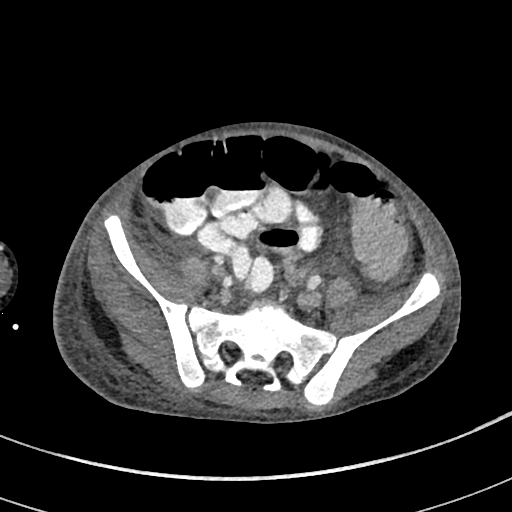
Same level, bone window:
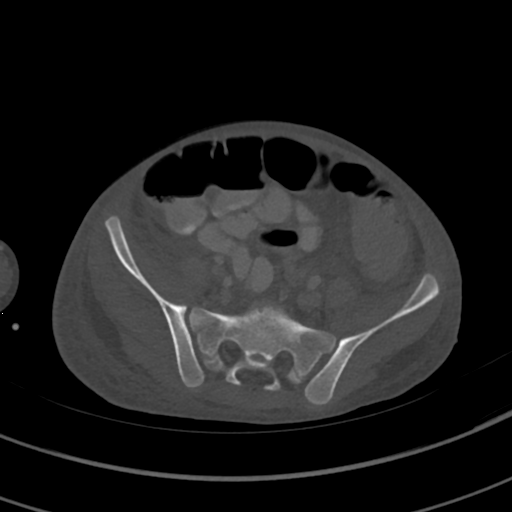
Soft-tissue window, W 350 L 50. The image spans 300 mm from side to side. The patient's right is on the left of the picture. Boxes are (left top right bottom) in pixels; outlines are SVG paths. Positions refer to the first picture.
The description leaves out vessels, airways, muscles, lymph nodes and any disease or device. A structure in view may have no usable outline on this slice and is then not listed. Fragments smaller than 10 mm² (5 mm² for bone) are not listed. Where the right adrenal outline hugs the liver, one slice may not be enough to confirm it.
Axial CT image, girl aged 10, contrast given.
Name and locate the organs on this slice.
Small intestine: outline M268 178L317 213L323 227V240L317 249L308 253L299 246L300 230L296 225L282 223L258 231L253 236V247L270 262L273 281L264 292L249 294L237 284L232 274L231 259L202 245L196 235L210 217L207 203L210 189L263 191L269 186Z. The large intestine is at outline M242 134L261 135L264 141L271 135L288 136L336 158L359 162L384 178L394 190L413 232L414 261L408 280L388 290L367 289L356 273L350 254L348 197L334 190L296 197L267 175L264 189L209 187L205 192L208 215L187 237L176 235L162 226L142 199L141 179L147 167L164 154L190 142Z; outline M275 226L295 227L298 232L297 247L306 255L317 256L318 258L319 272L311 274L305 283L297 289L291 288L283 278V262L281 256L278 254L264 255L255 246V236Z. Bones: outline M111 216H116L119 219L135 264L148 283L164 299L187 307L184 320L191 337L197 362L203 373V380L199 385L189 387L182 380L178 371L168 323L161 306L150 291L124 267L116 255L104 223Z; outline M265 306L278 308L302 325L335 338L333 348L322 353L297 383L288 377L295 365L292 354L286 349L276 353L272 368L279 388L274 390L264 388L274 382V377L263 368L245 366L237 370L235 377L239 385L226 380L227 371L245 360L242 348L230 339L221 341L215 352L223 368L218 371L208 368L200 357L189 321L193 308L241 316L255 308L260 311Z; outline M425 274H430L435 278L439 288L437 295L417 309L380 327L359 344L348 359L336 382L333 394L327 402L316 404L308 400L304 391L306 386L327 363L338 342L342 338L364 332L380 324L401 309Z. Skin surface: (1 243 18 307); outline M258 121L315 128L349 142L390 170L432 211L451 242L461 280L459 325L449 353L434 371L405 392L316 421L249 424L191 419L127 409L106 400L69 368L61 356L53 331L52 310L58 278L83 219L116 180L156 151L201 130L206 132L221 126Z.